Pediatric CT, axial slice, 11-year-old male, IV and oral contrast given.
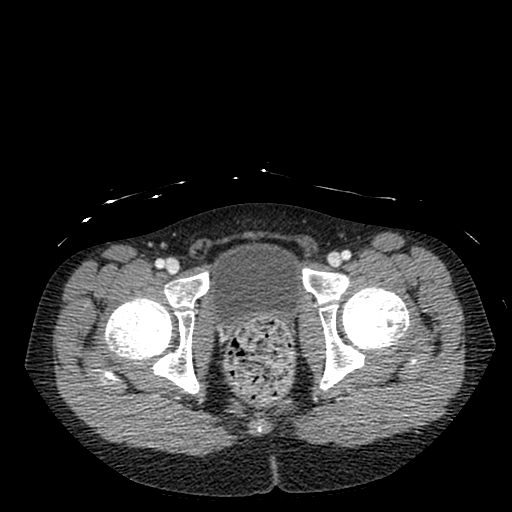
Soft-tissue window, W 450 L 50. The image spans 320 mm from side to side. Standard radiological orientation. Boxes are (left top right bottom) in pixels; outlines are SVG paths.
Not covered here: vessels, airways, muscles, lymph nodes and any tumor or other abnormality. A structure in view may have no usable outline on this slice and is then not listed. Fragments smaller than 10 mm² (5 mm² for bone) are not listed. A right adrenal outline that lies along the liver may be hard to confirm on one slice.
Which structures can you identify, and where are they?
| Organ or tissue | Where |
|---|---|
| Urinary bladder | outline M244 245L273 246L284 250L296 261L301 279V305L292 319L259 314L231 326L222 325L216 320L212 293L215 261L222 253Z |
| Rectum | outline M259 317H273L282 322L288 328L294 346V372L290 387L278 402L266 408H253L243 402L228 385L221 369V354L226 338L240 325Z |
| Right femoral head | (101 369 117 386); outline M136 297H150L159 300L166 307L172 319L171 336L167 349L157 357L146 361H133L119 357L107 348L104 341V329L111 311L123 302Z |
| Left femoral head | outline M369 286H376L395 293L402 299L408 310L409 324L403 339L398 344L386 349H362L348 338L343 328L342 311L345 303L357 291Z |
| Other bones | outline M188 310L193 312L194 318L191 335V362L193 373L199 384V389L196 393L185 391L166 377L156 375L152 369L153 365L160 358L169 353H174L177 350L180 344L179 320L174 312H185Z; (164 272 209 308); (302 268 349 304); outline M334 303L338 306L335 314L337 335L345 345L351 346L364 355V364L347 373L331 387L324 390L320 387V382L326 368V347L319 309Z |
| Skin surface | outline M249 202L300 206L355 222L421 232L447 246L463 263L475 284L493 339L487 363L475 386L446 425L416 454L382 477L362 485L321 493L270 491L246 497H204L157 489L128 477L80 441L50 407L28 371L26 352L40 298L52 275L67 259L98 244L147 234L208 210Z |